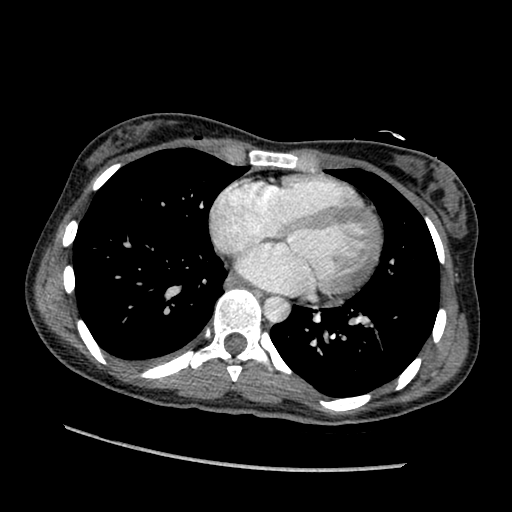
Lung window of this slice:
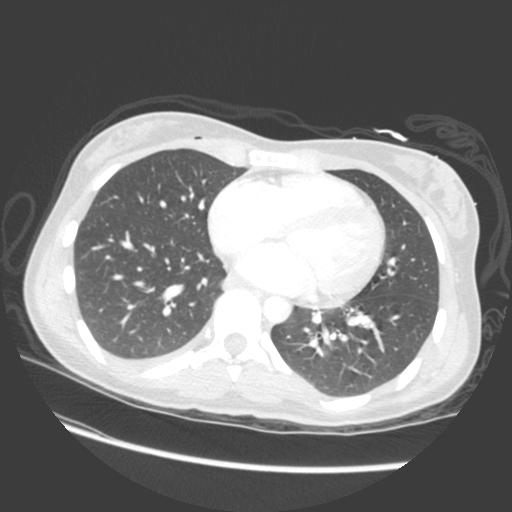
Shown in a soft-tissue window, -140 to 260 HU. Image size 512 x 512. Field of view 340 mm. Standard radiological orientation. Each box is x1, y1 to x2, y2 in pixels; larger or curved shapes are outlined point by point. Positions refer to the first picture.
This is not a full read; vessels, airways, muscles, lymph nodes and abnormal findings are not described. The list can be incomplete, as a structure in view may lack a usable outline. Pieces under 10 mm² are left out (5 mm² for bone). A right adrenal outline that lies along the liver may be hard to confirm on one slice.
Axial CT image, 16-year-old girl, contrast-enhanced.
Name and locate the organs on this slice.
Right breast: outline [158, 113, 189, 114, 206, 119, 210, 125, 210, 132, 203, 136, 175, 137, 115, 155, 89, 178, 85, 180, 74, 178, 71, 172, 77, 158, 98, 135, 132, 118]
Right lung: outline [176, 148, 192, 148, 232, 166, 246, 168, 216, 196, 207, 218, 213, 250, 227, 273, 222, 283, 223, 291, 205, 325, 187, 343, 163, 355, 125, 359, 98, 344, 79, 312, 73, 244, 93, 197, 120, 168, 159, 150] with a hole [172, 285, 179, 285, 181, 290, 166, 300, 163, 295]
Heart: outline [261, 171, 327, 174, 359, 190, 373, 206, 383, 230, 379, 257, 365, 281, 342, 302, 309, 307, 293, 297, 255, 287, 227, 265, 215, 250, 208, 217, 216, 198, 233, 182]
Vertebral canal: x1=223 y1=332 x2=247 y2=353
Esophagus: x1=223 y1=274 x2=239 y2=287
Left lung: outline [353, 168, 384, 180, 425, 223, 437, 257, 439, 298, 429, 334, 401, 371, 364, 393, 329, 395, 284, 360, 270, 332, 274, 326, 286, 321, 296, 306, 309, 309, 312, 322, 320, 324, 323, 314, 343, 308, 369, 282, 382, 262, 386, 230, 376, 204, 365, 191, 332, 173] with a hole [391, 257, 396, 259, 396, 263, 388, 266, 387, 261] with a hole [350, 307, 368, 315, 376, 324, 383, 351, 370, 328, 347, 324, 345, 314] with a hole [322, 327, 330, 332, 338, 329, 348, 339, 343, 342, 337, 338, 330, 347, 323, 343] with a hole [316, 334, 324, 352, 322, 357, 314, 348, 303, 345]
Left breast: outline [353, 140, 378, 142, 422, 152, 444, 163, 458, 178, 472, 203, 477, 222, 473, 244, 465, 249, 454, 246, 443, 222, 425, 199, 369, 161, 348, 155, 347, 145]
Bone: x1=62 y1=221 x2=77 y2=246; x1=63 y1=266 x2=74 y2=292; outline [80, 320, 83, 322, 96, 343, 105, 363, 98, 361, 94, 357, 82, 339, 77, 325]; outline [116, 164, 119, 164, 118, 168, 98, 188, 94, 189, 93, 184, 97, 178, 108, 168]; outline [234, 289, 246, 290, 256, 299, 260, 334, 268, 335, 279, 356, 289, 368, 289, 373, 275, 367, 266, 349, 263, 350, 268, 360, 266, 364, 256, 362, 252, 358, 240, 359, 238, 355, 246, 348, 247, 340, 238, 331, 232, 331, 223, 339, 224, 349, 230, 355, 227, 359, 209, 358, 195, 368, 189, 363, 186, 367, 161, 378, 142, 375, 149, 369, 167, 363, 189, 351, 195, 353, 208, 346, 216, 334, 214, 329, 216, 306, 224, 294]; x1=206 y1=330 x2=209 y2=336; x1=227 y1=365 x2=241 y2=381; x1=250 y1=150 x2=297 y2=167; outline [363, 395, 368, 395, 369, 399, 362, 405, 349, 410, 336, 411, 329, 409, 320, 403, 321, 401, 329, 402, 337, 399]; outline [418, 358, 420, 360, 420, 365, 414, 376, 403, 387, 397, 389, 396, 388, 398, 385, 398, 380, 401, 374, 413, 361]; outline [426, 218, 433, 224, 441, 240, 444, 250, 443, 262, 441, 262, 438, 257, 432, 235, 426, 222]; x1=433 y1=309 x2=446 y2=342
Body surface (skin): outline [159, 112, 210, 118, 278, 142, 389, 142, 428, 154, 448, 166, 469, 194, 477, 218, 473, 277, 479, 305, 479, 344, 473, 365, 461, 384, 443, 399, 399, 417, 357, 425, 316, 427, 283, 419, 152, 405, 97, 385, 57, 359, 38, 335, 26, 305, 24, 286, 34, 247, 74, 163, 87, 145, 116, 124]